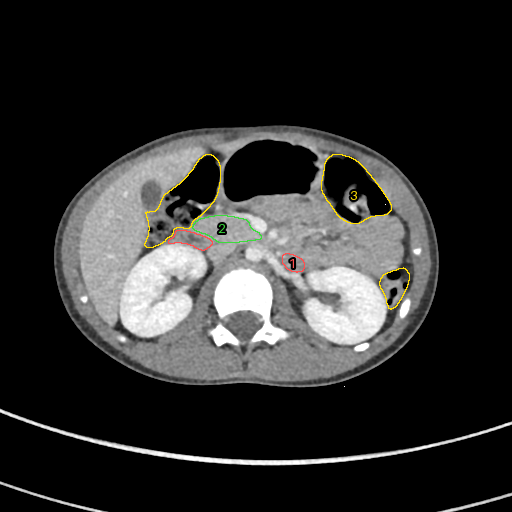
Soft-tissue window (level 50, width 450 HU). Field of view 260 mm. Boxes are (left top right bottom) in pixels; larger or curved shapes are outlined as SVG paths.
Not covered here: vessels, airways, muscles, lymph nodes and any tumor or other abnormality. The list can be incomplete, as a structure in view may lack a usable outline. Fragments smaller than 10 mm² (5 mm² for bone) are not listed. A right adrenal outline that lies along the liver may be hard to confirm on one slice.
CT, axial slice, female, 5 years old, contrast given.
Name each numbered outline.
1: duodenum
2: pancreas
3: large bowel
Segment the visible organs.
| Structure | Location |
|---|---|
| Liver | outline M198 146L202 153L188 171L165 191L155 177L145 180L139 188L138 199L147 230L141 248L125 275L116 319L110 325L96 310L82 274L79 244L84 219L99 195L127 170L148 160Z; (214 138 247 153) |
| Right kidney | outline M175 244L199 251L205 259L206 269L196 280L184 275H173L163 286L161 299L169 302L179 294H186L191 300V308L177 325L164 333L147 337L136 335L123 324L120 317V299L126 279L144 256L161 246Z |
| Gallbladder | (140 179 161 209) |
| Large bowel | outline M205 154L213 155L220 165V182L214 201L192 222L189 228L177 227L173 230L172 235L162 243L146 247L144 243L149 227L145 212L154 211L163 195L178 184L198 159Z; outline M332 154L349 156L366 169L391 204V210L387 214L371 216L359 223L347 222L336 214L321 190L324 163Z; (379 267 409 309) |
| Duodenum | outline M176 230H186L200 234L209 238L212 241V244L206 249L201 250L186 243H168V240L174 235Z; (282 253 304 272) |
| Pancreas | (192 215 261 242) |
| Stomach | outline M259 138L292 141L316 151L321 158L322 167L314 188L305 195L259 196L241 205L228 202L222 193L224 164L232 154Z |
| Vertebral canal | (229 312 257 337) |
| Small bowel | outline M313 192L320 193L335 216L346 224L355 226L371 218L386 216L398 218L404 230L399 265L383 271L377 279L342 264L324 269L309 267L301 256L290 250L322 249L350 236L324 230L299 238L284 237L248 206L252 200L259 198L304 197Z |
| Left kidney | outline M335 266L350 268L367 276L377 286L385 303V318L379 329L367 339L354 344H339L320 336L311 328L302 311L304 302L309 298H315L328 305L335 313L341 310L342 296L338 292L315 290L306 282L308 272L324 271Z |
| Bone | (210 324 238 345); outline M238 269L261 274L268 281L272 293L269 322L274 327L284 331L286 333L285 337L279 338L272 344L265 340L252 341L256 332L263 326L264 321L260 314L250 309H239L223 317L219 315L214 303L216 287L223 276L232 270Z; (354 343 368 351); (399 299 410 317) |
| Body surface (skin) | outline M217 126H299L330 132L382 155L411 182L434 227L438 251L437 281L423 321L393 355L364 373L327 385L181 384L156 379L123 365L79 330L64 306L54 270L56 233L71 200L97 173L131 150L174 132Z |